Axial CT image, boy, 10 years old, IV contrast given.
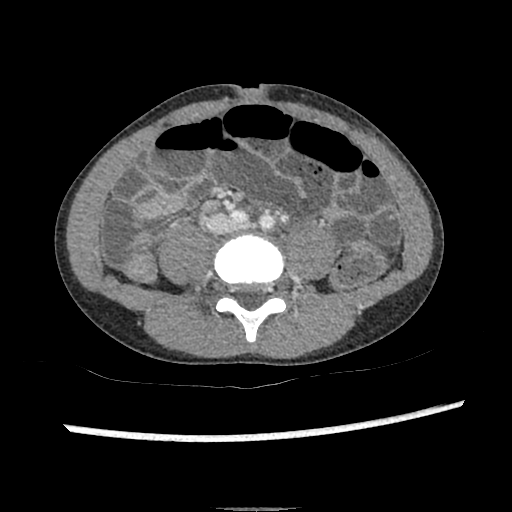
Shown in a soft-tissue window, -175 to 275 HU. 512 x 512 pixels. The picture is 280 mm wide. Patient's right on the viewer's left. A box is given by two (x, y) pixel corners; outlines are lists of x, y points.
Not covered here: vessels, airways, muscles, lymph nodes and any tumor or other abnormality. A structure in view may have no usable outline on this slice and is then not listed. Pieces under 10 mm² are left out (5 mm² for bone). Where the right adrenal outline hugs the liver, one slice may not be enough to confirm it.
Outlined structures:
Small bowel: outline (257, 103) (276, 106) (294, 116) (286, 138) (287, 147) (293, 153) (342, 175) (355, 173) (365, 158) (378, 165) (401, 219) (399, 246) (388, 268) (381, 274) (378, 257) (367, 249) (341, 251) (323, 217) (292, 223) (285, 211) (265, 207) (255, 221) (250, 221) (250, 214) (236, 206) (243, 195) (225, 180) (213, 185) (203, 201) (167, 227) (156, 252) (139, 249) (125, 260) (120, 269) (108, 266) (102, 254) (102, 215) (112, 186) (124, 167) (166, 128) (232, 106); area 77.3 cm²
Large bowel: (123, 252)-(158, 283); outline (299, 119) (333, 128) (357, 145) (363, 153) (358, 169) (350, 173) (337, 172) (291, 149) (288, 144) (290, 129) (295, 121); (328, 251)-(379, 291); area 15.2 cm²
Bone: outline (250, 234) (268, 241) (277, 248) (283, 262) (281, 273) (277, 278) (266, 283) (254, 281) (251, 283) (229, 283) (224, 281) (214, 267) (217, 252) (230, 240); outline (224, 297) (231, 298) (242, 308) (248, 311) (253, 311) (259, 308) (273, 297) (282, 299) (286, 307) (282, 312) (274, 312) (268, 314) (258, 326) (255, 340) (251, 342) (246, 339) (246, 334) (242, 323) (231, 311) (218, 311) (216, 309) (216, 304) (220, 299)
Body surface (skin): outline (213, 84) (283, 84) (329, 96) (370, 121) (412, 164) (437, 206) (443, 229) (443, 252) (431, 290) (419, 308) (397, 329) (365, 347) (317, 363) (194, 365) (173, 363) (139, 353) (105, 333) (79, 308) (64, 284) (55, 251) (56, 221) (67, 191) (93, 156) (131, 122) (172, 96)